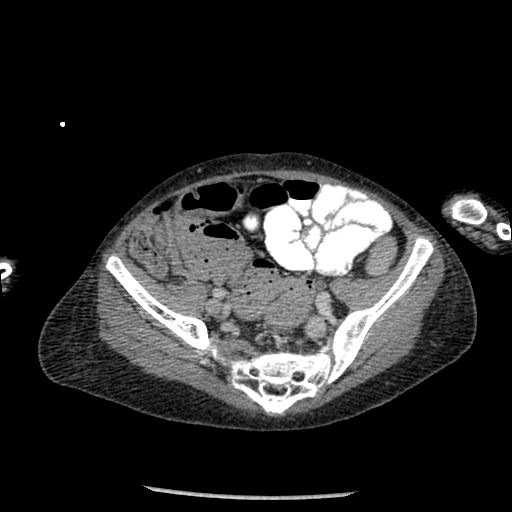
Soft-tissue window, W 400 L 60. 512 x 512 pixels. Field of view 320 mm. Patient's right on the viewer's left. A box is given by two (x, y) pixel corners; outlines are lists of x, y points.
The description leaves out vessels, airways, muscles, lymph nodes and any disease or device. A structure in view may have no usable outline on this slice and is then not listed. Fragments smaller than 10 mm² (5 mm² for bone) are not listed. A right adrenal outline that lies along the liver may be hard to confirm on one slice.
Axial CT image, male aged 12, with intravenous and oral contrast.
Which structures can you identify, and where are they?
- Small intestine: outline (160, 223) (165, 239) (173, 246) (177, 254) (183, 271) (182, 275) (172, 274) (171, 264) (169, 260) (157, 247) (154, 241) (155, 231); outline (286, 177) (316, 180) (362, 192) (390, 214) (393, 226) (357, 255) (351, 268) (341, 276) (321, 275) (313, 270) (291, 271) (270, 255) (261, 233) (247, 231) (242, 223) (242, 217) (249, 212) (281, 208) (290, 202) (290, 192) (281, 181)
- Large intestine: outline (219, 181) (231, 182) (240, 195) (256, 184) (278, 182) (288, 195) (284, 203) (274, 207) (236, 207) (218, 217) (236, 228) (254, 254) (270, 259) (279, 272) (313, 278) (315, 292) (307, 317) (285, 333) (275, 333) (263, 321) (236, 320) (231, 309) (231, 292) (226, 285) (191, 277) (176, 244) (168, 236) (160, 211) (152, 241) (167, 262) (166, 278) (163, 281) (157, 279) (128, 253) (133, 229) (152, 206) (156, 204) (159, 209) (160, 202) (167, 198); outline (385, 234) (390, 234) (394, 236) (397, 240) (398, 249) (395, 261) (392, 266) (383, 274) (369, 273) (365, 267) (368, 260) (370, 249) (372, 245)
- Bones: (1, 262)-(11, 278); outline (111, 256) (118, 258) (137, 282) (162, 305) (176, 313) (201, 320) (206, 327) (210, 346) (201, 350) (190, 345) (147, 312) (106, 267); outline (418, 238) (431, 244) (431, 253) (408, 288) (370, 326) (351, 363) (334, 380) (329, 383) (326, 377) (313, 396) (298, 399) (281, 412) (267, 411) (233, 385) (232, 366) (236, 362) (247, 363) (264, 355) (280, 353) (315, 356) (325, 347) (327, 349) (323, 353) (329, 357) (329, 377) (336, 364) (332, 347) (336, 331) (352, 312) (370, 308) (386, 294) (403, 271) with a hole (298, 371) (304, 373) (299, 382) (292, 378) with a hole (265, 385) (284, 386) (287, 390) (281, 396) (267, 395) (263, 392); outline (470, 199) (478, 201) (486, 211) (485, 218) (480, 223) (476, 224) (462, 221) (455, 218) (452, 214) (452, 207) (458, 201); (496, 223)-(509, 239)
- Skin surface: outline (1, 255) (12, 258) (16, 262) (18, 267) (17, 277) (9, 285) (1, 285); outline (276, 152) (309, 154) (348, 168) (398, 196) (441, 231) (461, 261) (475, 298) (475, 335) (458, 358) (397, 397) (368, 411) (328, 425) (288, 431) (249, 431) (169, 421) (61, 385) (44, 372) (38, 343) (47, 317) (83, 272) (106, 235) (132, 206) (170, 176) (199, 162) (236, 153); outline (461, 189) (474, 190) (491, 198) (510, 215) (510, 253) (495, 254) (485, 251) (444, 222) (442, 218) (443, 201) (452, 192)